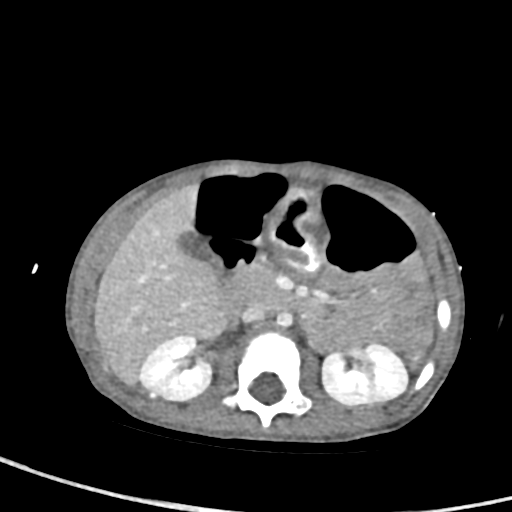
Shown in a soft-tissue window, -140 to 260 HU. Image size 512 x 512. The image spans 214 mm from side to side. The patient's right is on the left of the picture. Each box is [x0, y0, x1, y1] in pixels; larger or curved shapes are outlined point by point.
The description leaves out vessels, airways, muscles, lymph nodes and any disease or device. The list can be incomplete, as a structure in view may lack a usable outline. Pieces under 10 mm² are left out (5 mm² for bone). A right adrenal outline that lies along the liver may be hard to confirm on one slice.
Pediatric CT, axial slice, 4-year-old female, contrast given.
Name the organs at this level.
Liver, right kidney, gallbladder, large intestine, duodenum, pancreas, spinal canal, stomach, small intestine and left kidney.
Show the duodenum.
At [219, 270, 249, 331]; [269, 248, 322, 278]; [294, 298, 345, 351].
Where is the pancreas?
At [246, 266, 291, 312].
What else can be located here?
Liver: outline 194,182 197,190 192,221 177,233 173,246 181,254 203,262 213,270 225,299 227,323 216,336 207,340 201,341 189,333 177,333 161,340 143,358 137,371 137,385 129,385 112,371 96,337 93,314 98,285 111,256 137,219 163,196
Right kidney: outline 182,335 193,336 197,341 196,345 184,356 191,361 188,368 192,368 196,358 201,357 211,366 212,378 205,390 191,399 178,402 159,397 145,388 140,379 140,370 148,355 157,346
Gallbladder: outline 184,230 191,230 196,233 214,255 221,261 222,267 219,270 216,271 206,261 196,259 184,254 176,247 175,240 177,236
Large intestine: outline 267,170 287,176 290,188 268,218 263,254 251,270 226,270 223,261 193,227 200,180 217,173 248,174; outline 329,183 341,183 361,190 392,209 414,231 418,243 416,252 398,265 362,274 345,274 329,267 322,253 319,202 321,188; [401, 347, 427, 374]
Spinal canal: [252, 374, 283, 404]
Stomach: outline 299,186 309,188 317,197 319,249 312,256 293,255 281,251 273,247 267,238 267,229 275,209 291,191
Small intestine: outline 419,252 435,298 435,338 431,348 411,345 396,351 381,342 371,342 360,348 341,345 348,329 338,310 349,306 362,293 355,290 345,296 337,296 315,289 313,283 322,268 325,266 339,274 359,276 399,266
Left kidney: outline 373,343 389,348 405,366 408,382 404,391 392,399 358,405 346,405 333,399 322,382 322,364 326,355 335,351 342,352 348,369 361,369 362,354 366,347
Bones: [147, 391, 155, 400]; outline 266,333 277,333 293,342 299,355 298,387 301,394 310,400 311,405 299,415 278,412 271,418 269,425 264,427 260,417 254,411 242,410 237,403 232,406 223,401 234,396 239,389 238,368 250,342 with a hole 262,371 275,372 286,389 283,398 270,406 260,403 247,391 248,385; [415, 362, 433, 389]; [438, 300, 450, 328]
Skin surface: outline 234,159 270,164 323,162 377,178 416,198 443,228 455,252 463,282 465,315 461,342 451,369 431,401 403,427 337,445 212,439 139,421 105,397 88,377 68,334 65,297 72,264 90,229 120,197 160,174 191,164